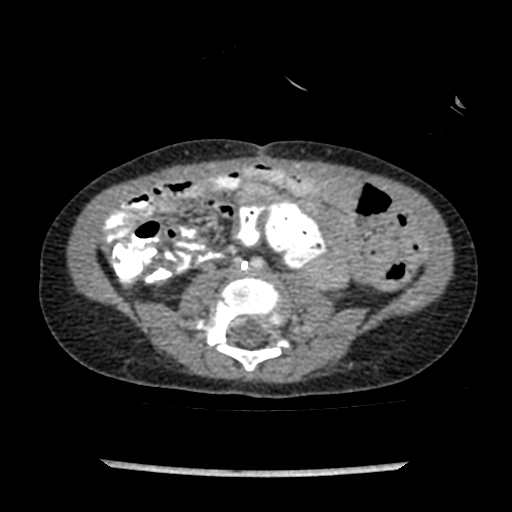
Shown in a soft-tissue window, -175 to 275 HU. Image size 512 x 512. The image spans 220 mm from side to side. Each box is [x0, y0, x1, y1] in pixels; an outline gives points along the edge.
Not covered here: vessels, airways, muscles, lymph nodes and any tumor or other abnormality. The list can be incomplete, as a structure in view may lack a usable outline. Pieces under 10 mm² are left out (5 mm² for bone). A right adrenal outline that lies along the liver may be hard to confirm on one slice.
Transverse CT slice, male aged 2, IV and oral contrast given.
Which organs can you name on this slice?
Small intestine and large intestine.
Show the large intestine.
Outline 220,170 240,170 243,173 240,188 182,201 160,218 164,230 162,255 173,273 154,283 139,279 130,288 121,284 106,262 107,250 100,238 109,211 128,195 147,186; outline 271,199 286,199 296,203 318,224 327,245 323,255 297,270 292,270 268,246 249,248 235,240 232,229 238,207.
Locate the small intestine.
Outline 256,162 356,176 398,194 416,209 423,221 429,240 425,261 409,282 398,287 375,287 358,279 331,286 311,285 301,271 330,253 328,234 322,223 298,200 272,196 238,201 233,206 232,247 228,257 209,260 177,274 176,267 165,256 167,215 182,206 239,192 245,185 248,166.
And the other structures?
Bones: outline 244,278 259,279 271,284 278,295 277,301 267,313 238,314 230,321 225,330 225,343 249,351 275,347 282,340 288,344 286,347 279,347 281,351 279,355 258,362 251,370 247,370 234,357 219,351 217,343 210,345 207,342 207,331 202,327 197,327 200,321 205,327 211,327 214,324 213,318 216,314 217,304 224,301 222,292 231,282; [270, 316, 279, 324]
Skin surface: outline 198,139 256,143 303,140 344,146 398,166 437,190 465,223 477,262 473,306 453,344 424,370 393,385 350,394 278,400 138,385 100,374 74,359 50,331 40,304 41,252 53,221 79,191 105,172 158,148